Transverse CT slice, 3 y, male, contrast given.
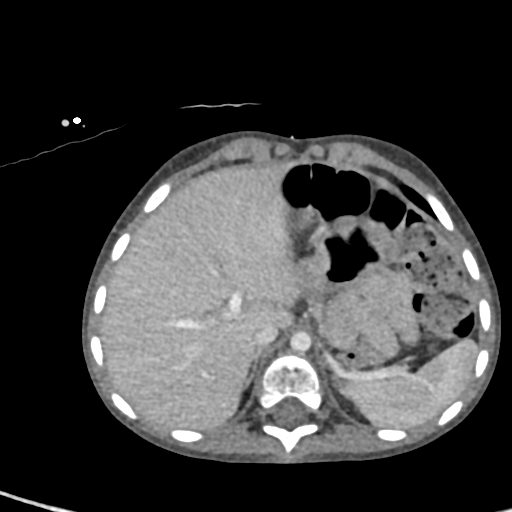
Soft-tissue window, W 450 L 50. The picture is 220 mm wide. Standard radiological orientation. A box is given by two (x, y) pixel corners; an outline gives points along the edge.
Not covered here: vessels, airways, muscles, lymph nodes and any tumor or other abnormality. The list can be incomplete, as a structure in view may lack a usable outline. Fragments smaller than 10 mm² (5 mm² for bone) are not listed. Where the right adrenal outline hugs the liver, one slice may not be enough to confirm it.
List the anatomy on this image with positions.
| Organ or tissue | Where |
|---|---|
| Liver | outline (273, 165) (285, 168) (277, 181) (277, 196) (289, 229) (294, 261) (297, 300) (293, 314) (282, 325) (265, 323) (255, 331) (258, 350) (247, 371) (237, 408) (226, 421) (212, 427) (183, 428) (149, 423) (114, 387) (104, 364) (100, 323) (114, 268) (138, 226) (181, 187) (225, 170) |
| Right adrenal gland | (244, 358)-(257, 388) |
| Spinal canal | (274, 400)-(306, 427) |
| Large intestine | outline (304, 159) (333, 162) (380, 180) (416, 207) (451, 241) (461, 256) (475, 300) (476, 326) (470, 335) (455, 341) (426, 341) (423, 338) (410, 303) (410, 275) (388, 239) (372, 225) (360, 221) (345, 221) (331, 226) (313, 220) (301, 225) (293, 222) (281, 201) (279, 186) (286, 169) (293, 162) |
| Stomach | outline (352, 222) (371, 227) (385, 239) (390, 249) (387, 265) (376, 275) (339, 291) (320, 296) (306, 295) (299, 284) (298, 263) (315, 249) (326, 233) |
| Pancreas | (313, 311)-(324, 336); (331, 374)-(342, 387) |
| Small intestine | outline (391, 268) (401, 270) (409, 277) (407, 300) (419, 339) (414, 346) (400, 341) (397, 353) (379, 363) (350, 368) (336, 355) (343, 351) (334, 346) (326, 335) (325, 307) (337, 294) |
| Spleen | outline (466, 339) (475, 342) (477, 354) (465, 387) (451, 403) (416, 425) (401, 429) (378, 427) (339, 390) (348, 381) (378, 381) (410, 376) (447, 348) |
| Bones | (92, 339)-(101, 359); (94, 289)-(105, 309); (113, 237)-(128, 257); (114, 396)-(131, 414); (146, 186)-(168, 209); (175, 430)-(197, 441); (263, 356)-(319, 407); outline (270, 426) (281, 428) (287, 431) (294, 430) (302, 426) (311, 426) (313, 430) (303, 435) (292, 447) (287, 448) (278, 438) (267, 431) (267, 428); (381, 430)-(402, 439); (430, 199)-(450, 226); (441, 404)-(459, 421); (464, 253)-(478, 276); (476, 353)-(487, 372); (480, 303)-(489, 325) |
| Skin surface | outline (246, 130) (294, 137) (355, 134) (390, 142) (422, 161) (463, 213) (495, 281) (500, 308) (499, 350) (491, 378) (478, 402) (458, 424) (440, 437) (411, 451) (380, 459) (314, 464) (219, 462) (187, 457) (150, 443) (119, 421) (104, 404) (84, 358) (82, 316) (88, 283) (108, 234) (140, 188) (169, 158) (207, 138) |